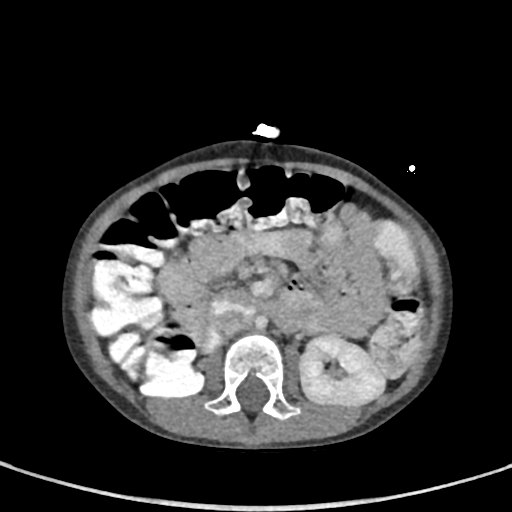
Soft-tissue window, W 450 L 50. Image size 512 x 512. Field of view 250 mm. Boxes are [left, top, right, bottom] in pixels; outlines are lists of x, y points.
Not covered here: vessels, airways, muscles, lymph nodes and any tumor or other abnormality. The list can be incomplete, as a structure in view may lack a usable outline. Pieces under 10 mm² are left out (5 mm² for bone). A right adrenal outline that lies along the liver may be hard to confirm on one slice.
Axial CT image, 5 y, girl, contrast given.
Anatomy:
Large bowel: outline 250,164 280,165 326,174 346,184 347,196 315,227 300,222 256,229 230,218 225,231 200,233 186,243 175,245 156,272 154,286 163,299 165,314 180,321 197,338 198,349 192,365 204,375 204,385 198,392 184,397 144,395 112,362 107,342 90,326 88,313 93,302 89,257 93,245 108,223 147,190 194,170; outline 402,295 415,296 423,302 426,320 425,336 421,347 405,372 397,379 389,379 370,354 368,340 386,319 390,300. Small bowel: outline 346,202 368,211 375,220 390,217 400,222 411,238 419,267 417,288 411,293 391,296 385,317 367,336 345,339 330,332 304,335 302,309 294,299 276,295 281,278 273,267 260,267 246,279 234,271 212,285 215,291 207,300 201,343 179,318 171,315 168,302 156,286 156,276 176,247 185,251 202,234 225,233 230,220 261,232 293,226 313,230. The duodenum is at outline 237,286 254,298 279,298 295,302 300,309 299,329 294,333 286,333 264,315 258,315 252,320 233,317 219,326 224,337 221,346 214,352 202,353 210,299 217,293. Vertebral canal at outline 247,377 259,378 265,385 268,392 268,397 265,403 261,408 257,410 245,409 241,405 238,398 237,390 244,379. Left kidney: outline 325,334 349,342 369,355 386,379 385,388 377,398 360,405 319,404 305,395 299,373 300,356 311,339. Bone at outline 247,336 263,336 277,348 281,359 283,398 289,406 297,410 296,413 285,418 267,413 264,407 270,397 270,392 261,378 253,380 244,377 238,384 235,397 239,408 236,411 216,413 207,406 209,402 219,398 225,389 224,370 229,350 236,342. Body surface (skin): outline 227,141 304,146 348,160 374,175 411,204 433,227 445,247 453,274 453,323 443,360 427,386 410,403 378,427 354,439 333,445 281,448 234,448 173,441 147,431 113,407 84,376 68,348 60,307 62,280 70,248 88,215 110,194 149,170 191,150.